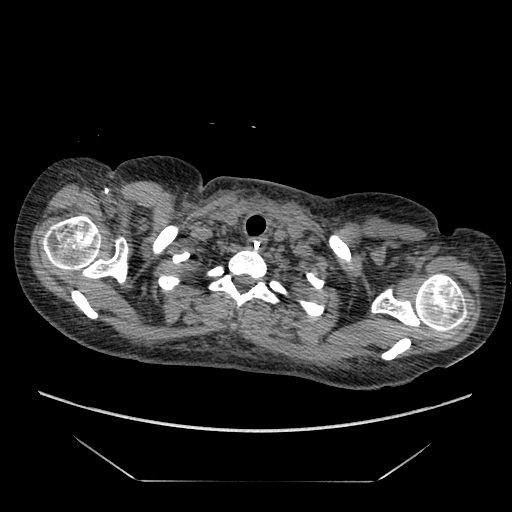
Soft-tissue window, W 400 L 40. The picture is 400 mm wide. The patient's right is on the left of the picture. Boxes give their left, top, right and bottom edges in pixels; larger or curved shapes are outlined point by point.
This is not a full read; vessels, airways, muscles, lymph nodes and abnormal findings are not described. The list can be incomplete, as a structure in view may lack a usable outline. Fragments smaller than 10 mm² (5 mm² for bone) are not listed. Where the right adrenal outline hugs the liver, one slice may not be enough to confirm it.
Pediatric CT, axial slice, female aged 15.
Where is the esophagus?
Outline (252, 237) (265, 238) (267, 241) (265, 249) (256, 251) (248, 248) (246, 245) (246, 241) (248, 238).
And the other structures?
- Spinal canal: outline (239, 274) (247, 274) (251, 276) (253, 279) (253, 284) (249, 289) (243, 291) (235, 286) (233, 282) (235, 277)
- Bones: outline (77, 216) (86, 217) (99, 234) (99, 246) (93, 259) (95, 262) (111, 259) (116, 252) (116, 242) (119, 239) (125, 242) (127, 268) (123, 281) (120, 282) (112, 275) (89, 277) (83, 273) (83, 267) (65, 269) (50, 259) (44, 248) (47, 229); outline (74, 291) (78, 291) (83, 295) (90, 307) (95, 312) (95, 317) (89, 317) (76, 304) (72, 298) (72, 293); outline (168, 226) (173, 226) (177, 229) (175, 237) (163, 249) (159, 252) (156, 252) (154, 250) (154, 242) (162, 230); outline (162, 276) (172, 276) (176, 278) (178, 281) (170, 289) (164, 289) (158, 281); left=172, top=252, right=189, bottom=263; outline (218, 266) (222, 269) (221, 275) (228, 276) (236, 290) (240, 294) (248, 292) (259, 282) (262, 282) (274, 295) (276, 301) (271, 302) (259, 297) (252, 297) (241, 304) (238, 304) (236, 300) (227, 292) (220, 289) (211, 289) (210, 285) (213, 282) (217, 281) (221, 276) (210, 275) (209, 272); outline (242, 251) (255, 252) (262, 259) (265, 265) (265, 272) (261, 276) (253, 277) (248, 273) (234, 273) (230, 270) (229, 263) (231, 259); left=270, top=282, right=284, bottom=293; outline (302, 302) (313, 302) (321, 306) (323, 310) (318, 315) (310, 315) (302, 305); left=307, top=273, right=323, bottom=288; outline (332, 236) (338, 237) (347, 246) (350, 254) (348, 260) (338, 256) (332, 249) (330, 246) (330, 239); outline (435, 275) (443, 275) (451, 279) (463, 294) (465, 314) (451, 328) (436, 329) (421, 320) (416, 325) (409, 325) (389, 313) (372, 310) (374, 301) (381, 294) (390, 290) (396, 300) (408, 302) (415, 313) (418, 291) (427, 280); outline (403, 338) (409, 340) (409, 346) (391, 359) (385, 359) (382, 355)
- Skin surface: outline (147, 156) (177, 158) (190, 164) (207, 179) (265, 180) (325, 197) (362, 192) (392, 194) (427, 209) (444, 232) (462, 228) (482, 232) (496, 243) (505, 264) (507, 288) (497, 322) (478, 348) (455, 363) (432, 369) (400, 385) (368, 390) (346, 389) (277, 373) (148, 363) (86, 347) (50, 324) (26, 296) (14, 262) (18, 216) (37, 178) (59, 160) (86, 157) (117, 166)